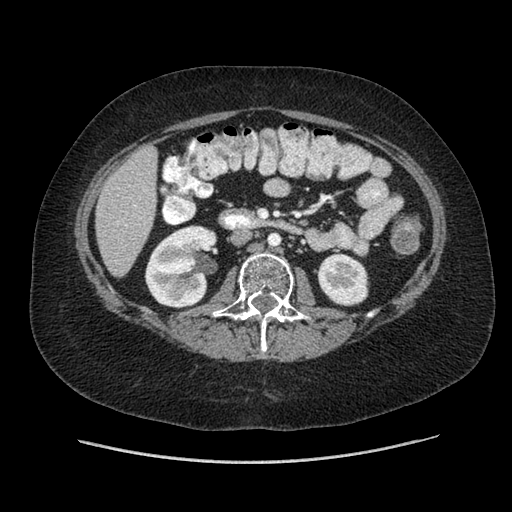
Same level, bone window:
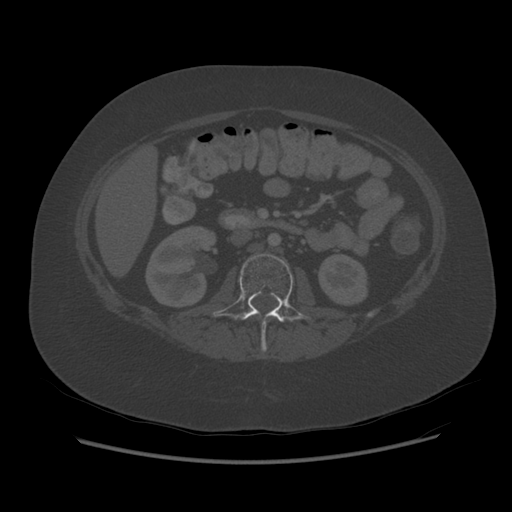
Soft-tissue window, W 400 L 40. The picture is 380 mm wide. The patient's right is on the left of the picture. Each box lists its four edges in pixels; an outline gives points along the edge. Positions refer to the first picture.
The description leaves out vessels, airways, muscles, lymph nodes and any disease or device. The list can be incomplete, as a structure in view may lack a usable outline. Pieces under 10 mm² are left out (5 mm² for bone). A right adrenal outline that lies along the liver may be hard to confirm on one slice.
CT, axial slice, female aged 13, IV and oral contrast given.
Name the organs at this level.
Liver, duodenum, small intestine, large intestine, right kidney and left kidney.
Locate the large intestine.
Outline (290, 121) (301, 123) (308, 130) (324, 128) (343, 141) (357, 144) (386, 160) (391, 167) (389, 174) (378, 177) (366, 172) (343, 178) (334, 173) (325, 179) (315, 180) (305, 174) (289, 176) (279, 169) (265, 175) (257, 165) (252, 170) (245, 167) (229, 169) (210, 181) (213, 191) (208, 197) (193, 198) (195, 211) (189, 219) (170, 223) (164, 218) (163, 165) (169, 156) (183, 153) (188, 139) (204, 130) (218, 131) (226, 125) (238, 130) (249, 127) (258, 132) (266, 126) (275, 130); outline (396, 214) (417, 214) (419, 216) (419, 220) (424, 226) (418, 237) (418, 246) (406, 258) (395, 257) (391, 250) (391, 224).
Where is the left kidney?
Outline (333, 254) (349, 256) (364, 266) (369, 279) (369, 290) (366, 298) (360, 303) (355, 305) (336, 303) (321, 289) (318, 281) (319, 267) (324, 259).
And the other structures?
- Liver: outline (148, 143) (155, 147) (157, 154) (155, 215) (137, 257) (120, 278) (107, 269) (102, 259) (95, 230) (96, 206) (109, 175) (133, 151)
- Duodenum: outline (228, 209) (251, 210) (256, 216) (260, 218) (287, 222) (298, 226) (302, 229) (303, 232) (301, 234) (296, 234) (274, 226) (264, 226) (254, 229) (243, 227) (238, 227) (230, 230) (226, 229) (220, 226) (218, 223) (218, 217) (221, 212)
- Small intestine: outline (273, 178) (281, 178) (289, 183) (290, 192) (286, 196) (274, 197) (268, 195) (263, 190) (265, 183); outline (370, 177) (382, 181) (392, 192) (399, 194) (403, 202) (399, 209) (394, 209) (389, 214) (383, 229) (370, 241) (367, 253) (361, 256) (349, 249) (339, 247) (323, 251) (314, 250) (305, 236) (309, 228) (326, 232) (336, 221) (344, 222) (354, 230) (356, 228) (365, 212) (357, 199) (356, 189) (364, 179)
- Right kidney: outline (191, 226) (211, 230) (216, 235) (209, 249) (199, 249) (194, 254) (195, 266) (205, 278) (205, 290) (198, 300) (189, 305) (166, 305) (161, 303) (148, 287) (146, 281) (148, 263) (154, 250) (164, 239)
- Bones: outline (257, 253) (269, 253) (285, 262) (292, 277) (292, 295) (288, 297) (288, 303) (304, 316) (292, 320) (285, 318) (283, 321) (273, 316) (266, 317) (265, 350) (261, 346) (262, 321) (265, 315) (278, 304) (267, 286) (251, 300) (251, 304) (259, 312) (258, 314) (242, 319) (232, 315) (214, 315) (213, 313) (223, 310) (233, 300) (239, 298) (241, 293) (239, 278) (242, 266) (249, 257); left=368, top=312, right=372, bottom=315
- Skin surface: outline (202, 66) (306, 66) (351, 74) (393, 92) (434, 129) (473, 188) (485, 225) (493, 274) (495, 307) (491, 332) (480, 359) (466, 375) (421, 401) (341, 427) (303, 431) (202, 431) (150, 421) (96, 403) (68, 386) (50, 368) (32, 333) (30, 287) (36, 222) (56, 170) (84, 128) (112, 100) (153, 78)